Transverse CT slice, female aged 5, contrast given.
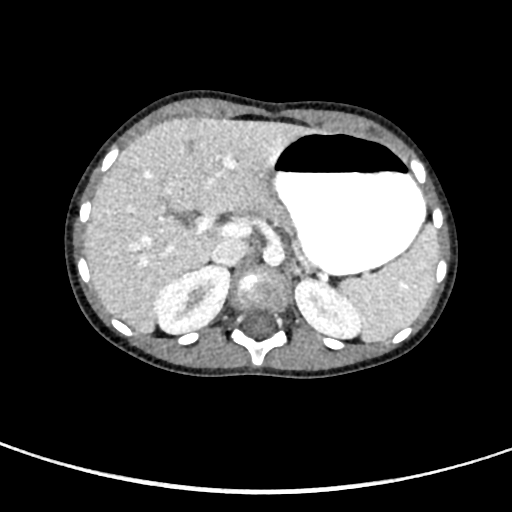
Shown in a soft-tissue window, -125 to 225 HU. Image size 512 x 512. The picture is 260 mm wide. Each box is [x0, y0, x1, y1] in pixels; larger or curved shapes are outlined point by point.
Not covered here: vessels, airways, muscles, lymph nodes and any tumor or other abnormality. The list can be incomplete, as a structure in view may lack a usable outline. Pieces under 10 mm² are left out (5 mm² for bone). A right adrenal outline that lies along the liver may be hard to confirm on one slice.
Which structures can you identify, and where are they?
The liver is at outline 183,118 281,123 313,129 293,136 277,149 266,175 269,198 257,210 219,213 168,207 164,211 166,216 177,220 197,236 220,236 222,239 213,246 205,263 161,287 152,303 155,328 142,333 115,317 96,291 85,250 88,219 95,195 120,155 152,128. Right kidney: outline 212,265 223,267 229,274 229,285 218,312 207,323 191,331 180,334 164,331 156,319 154,309 160,291 173,280. The duodenum is at outline 198,211 210,212 217,216 212,225 205,232 199,235 195,230 193,222 193,215 195,212. Spinal canal: outline 256,309 265,310 273,317 274,320 273,330 268,335 263,337 254,337 250,335 245,330 243,325 243,320 245,316 252,310. Pancreas: outline 270,200 279,203 285,211 291,224 293,231 292,234 278,222 259,213 261,207. Stomach at outline 309,132 340,132 368,137 387,145 403,159 425,201 424,221 403,253 379,267 347,275 328,273 305,258 294,226 273,189 270,169 277,152 288,141. Left adrenal gland at [292, 262, 305, 278]. Left kidney: outline 305,279 316,279 325,282 349,300 356,309 361,321 361,329 357,335 346,339 332,337 319,332 306,320 295,298 296,286. Spleen: outline 429,223 433,225 437,236 437,261 434,282 424,306 409,324 395,333 381,340 364,341 360,337 363,328 360,312 339,289 338,283 382,270 405,254 422,228. Bones at [78, 259, 89, 281]; [80, 202, 90, 221]; [101, 149, 117, 170]; [112, 319, 131, 335]; [178, 332, 198, 344]; outline 236,329 255,342 262,342 264,340 269,339 279,331 282,331 284,333 286,339 280,346 275,346 268,350 263,356 261,363 255,364 252,361 252,356 247,348 234,341 232,333; [240, 274, 258, 289]; [323, 338, 343, 349]; [393, 327, 411, 342]; [411, 160, 425, 182]; [433, 209, 442, 227]; [436, 261, 446, 281]. The skin surface is at outline 186,90 215,90 276,102 351,104 387,118 414,141 432,166 449,202 457,235 457,268 442,312 413,348 385,363 328,377 196,376 141,361 109,342 91,325 74,296 66,267 64,231 74,190 94,155 125,121 150,103.